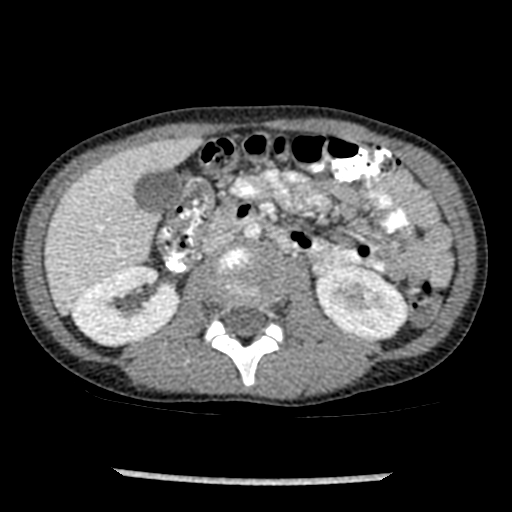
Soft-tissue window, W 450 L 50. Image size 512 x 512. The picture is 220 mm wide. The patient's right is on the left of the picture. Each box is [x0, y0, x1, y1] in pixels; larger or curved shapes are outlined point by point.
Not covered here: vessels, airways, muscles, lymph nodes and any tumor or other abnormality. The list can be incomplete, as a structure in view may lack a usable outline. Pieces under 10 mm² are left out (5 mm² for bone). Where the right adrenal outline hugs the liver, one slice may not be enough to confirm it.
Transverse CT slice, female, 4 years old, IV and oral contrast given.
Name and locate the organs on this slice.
| Organ or tissue | Where |
|---|---|
| Liver | outline 186,137 199,137 201,141 175,166 144,172 131,187 133,204 143,212 160,216 148,258 120,266 96,278 79,292 69,311 62,315 48,283 44,247 50,221 66,191 84,172 110,156 142,144 |
| Gallbladder | [133, 170, 182, 211] |
| Duodenum | outline 230,200 250,203 266,220 273,224 296,226 319,236 323,244 320,252 313,258 293,255 261,225 249,221 232,235 226,246 215,252 207,253 205,251 205,241 214,216 218,208 |
| Small intestine | outline 396,166 406,168 431,193 442,222 451,230 453,239 449,252 453,257 453,270 448,278 406,273 392,279 354,262 341,263 319,273 311,264 320,258 325,243 334,232 330,219 312,210 290,213 275,203 255,203 220,184 229,174 264,169 292,169 311,176 328,175 363,184 378,179 |
| Large intestine | outline 264,131 352,137 390,150 395,160 373,179 345,181 334,178 328,169 304,173 290,158 284,161 241,159 232,170 213,182 215,206 201,240 198,260 185,273 170,274 156,246 156,234 167,213 178,203 185,183 196,173 200,146 214,136; [396, 274, 446, 326] |
| Right kidney | outline 132,266 151,268 157,277 138,293 117,298 114,301 117,310 139,305 164,281 171,282 177,289 177,308 161,328 147,337 116,346 101,344 78,327 72,317 72,307 88,286 117,270 |
| Left kidney | outline 340,265 356,266 381,276 398,291 407,311 403,325 395,334 384,339 361,339 341,331 328,318 320,303 316,279 327,269 |
| Bones | outline 215,321 223,326 225,333 230,338 237,341 244,348 250,346 262,336 266,335 265,330 272,324 281,330 282,338 280,341 276,341 278,348 268,353 264,353 257,362 253,374 254,382 252,384 246,385 240,370 234,361 226,353 213,347 211,341 206,339 208,329; [222, 251, 246, 267] |
| Skin surface | outline 278,104 335,108 397,126 437,146 463,173 483,219 487,274 475,317 455,349 433,368 407,381 308,407 244,402 143,401 97,387 57,362 26,324 12,277 12,248 20,212 31,188 45,169 79,142 152,114 198,106 |